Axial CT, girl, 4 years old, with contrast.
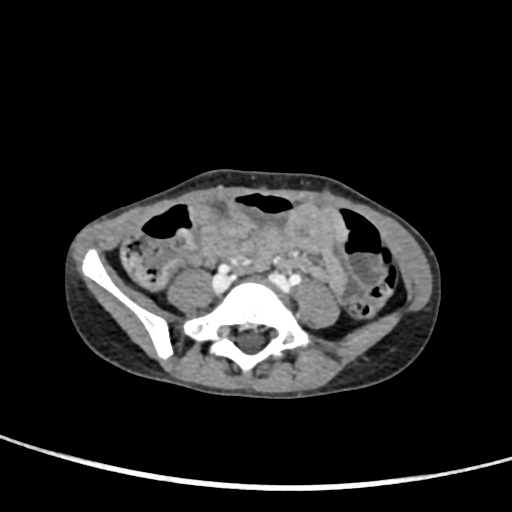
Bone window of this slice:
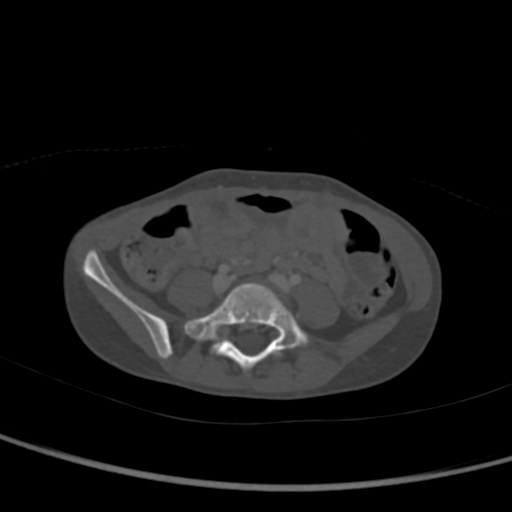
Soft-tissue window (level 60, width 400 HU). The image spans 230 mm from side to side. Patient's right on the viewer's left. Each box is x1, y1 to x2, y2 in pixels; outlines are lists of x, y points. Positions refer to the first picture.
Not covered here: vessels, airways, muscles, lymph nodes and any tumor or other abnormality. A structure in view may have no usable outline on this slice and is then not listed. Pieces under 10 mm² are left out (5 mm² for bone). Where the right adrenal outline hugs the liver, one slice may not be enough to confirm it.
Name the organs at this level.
Small intestine and large intestine.
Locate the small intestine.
Outline [248, 192, 274, 194, 298, 203, 332, 206, 345, 228, 341, 246, 343, 254, 347, 257, 359, 254, 377, 257, 384, 267, 383, 275, 367, 288, 363, 296, 340, 304, 332, 290, 305, 269, 272, 268, 254, 276, 236, 273, 232, 269, 234, 266, 251, 263, 251, 259, 245, 256, 232, 256, 211, 267, 193, 265, 190, 256, 198, 252, 200, 246, 192, 203].
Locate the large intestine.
Outline [175, 202, 186, 202, 191, 208, 194, 220, 193, 237, 198, 249, 189, 254, 187, 264, 173, 276, 164, 289, 158, 292, 149, 291, 134, 282, 125, 271, 120, 260, 121, 245, 142, 222]; outline [339, 207, 352, 208, 377, 226, 399, 270, 399, 281, 391, 297, 368, 319, 351, 316, 346, 309, 346, 304, 364, 298, 370, 287, 383, 278, 386, 267, 375, 254, 358, 252, 347, 255, 345, 253, 344, 241, 347, 228, 338, 211].
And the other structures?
Bones: outline [92, 249, 95, 250, 113, 284, 127, 298, 141, 308, 165, 321, 172, 350, 172, 353, 169, 356, 162, 358, 158, 355, 149, 332, 138, 316, 128, 306, 83, 272, 83, 260, 88, 251]; outline [243, 283, 261, 284, 270, 289, 290, 312, 308, 341, 271, 353, 244, 370, 231, 358, 211, 350, 217, 341, 215, 339, 198, 340, 185, 332, 186, 322, 211, 313, 235, 287] with a hole [246, 322, 272, 326, 279, 334, 255, 355, 243, 353, 229, 340, 220, 339, 216, 334, 220, 325]
Skin surface: outline [212, 170, 325, 176, 345, 184, 411, 225, 431, 248, 440, 274, 437, 317, 429, 339, 417, 357, 396, 375, 367, 387, 312, 397, 268, 399, 217, 395, 141, 377, 97, 355, 78, 334, 66, 304, 64, 269, 73, 239, 89, 222, 111, 210]